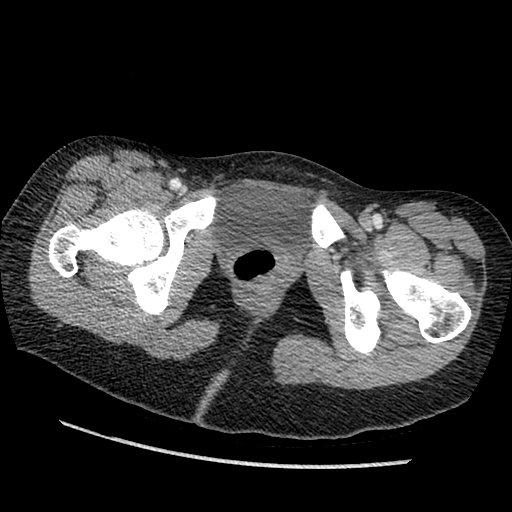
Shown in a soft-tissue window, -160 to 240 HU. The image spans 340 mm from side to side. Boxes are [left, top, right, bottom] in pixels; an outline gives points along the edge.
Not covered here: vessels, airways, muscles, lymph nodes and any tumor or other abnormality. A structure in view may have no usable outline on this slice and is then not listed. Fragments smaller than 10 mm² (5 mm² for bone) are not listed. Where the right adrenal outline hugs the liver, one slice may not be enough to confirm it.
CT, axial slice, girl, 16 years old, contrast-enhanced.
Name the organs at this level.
Upper right femur, bladder, uterus with cervix, rectum and upper left femur.
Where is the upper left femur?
Outline 390,271 402,271 436,284 450,293 457,293 470,309 469,318 463,329 444,341 431,342 425,339 420,332 418,320 402,307 389,291 386,277.
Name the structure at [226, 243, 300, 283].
Uterus with cervix.
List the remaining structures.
- Upper right femur: outline 135,209 150,214 161,229 163,241 156,255 139,263 124,264 104,257 91,247 83,247 74,255 77,270 73,274 66,276 55,268 50,259 49,249 51,239 58,230 73,226 88,232 123,212
- Bladder: outline 231,185 245,185 309,198 312,206 306,251 296,254 279,243 261,240 244,241 230,249 220,248 215,233 216,208 221,191
- Rectum: [238, 280, 278, 315]
- Remaining bones: outline 208,196 215,200 212,220 203,229 192,228 187,232 183,241 182,258 168,292 168,303 159,313 148,313 136,301 133,286 128,280 129,273 137,266 145,266 154,262 158,255 162,257 167,253 170,246 164,221 167,216 187,203; [312, 205, 343, 248]; [340, 270, 380, 353]
- Body surface (skin): outline 89,136 126,138 192,157 252,150 283,152 316,162 368,188 444,190 478,202 510,234 511,271 510,296 501,326 475,386 456,407 406,427 371,431 345,439 292,441 253,433 219,433 155,415 115,399 26,352 16,342 1,296 1,220 26,182 49,156 66,144